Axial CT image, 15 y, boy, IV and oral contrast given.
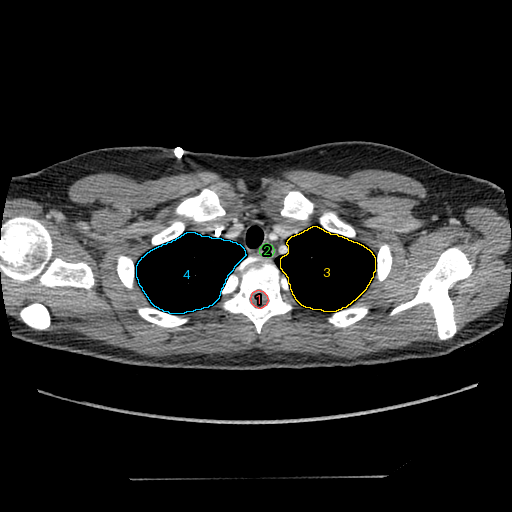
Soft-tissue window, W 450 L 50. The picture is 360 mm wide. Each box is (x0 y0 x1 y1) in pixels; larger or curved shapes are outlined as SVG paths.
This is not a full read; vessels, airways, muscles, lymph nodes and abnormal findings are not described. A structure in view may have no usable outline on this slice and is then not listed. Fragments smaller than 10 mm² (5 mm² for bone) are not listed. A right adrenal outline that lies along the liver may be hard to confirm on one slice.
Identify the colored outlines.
1: spinal canal
2: esophagus
3: left lung
4: right lung
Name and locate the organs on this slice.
- Right lung: outline M186 232L236 242L244 248L246 255L227 276L219 298L212 305L184 313H169L150 302L138 283L136 265L150 250Z
- Spinal canal: outline M256 290L263 291L268 298L266 305L261 308L254 306L250 300L252 292Z
- Esophagus: (259 243 274 257)
- Left lung: outline M312 226L357 242L375 257V271L366 289L346 307L336 311L301 305L292 294L288 278L280 268V258L288 252L287 240Z
- Skeleton: outline M18 217L35 220L41 224L47 231L52 244L51 254L44 261L45 263L41 270L36 275L25 280H13L1 268L0 246L3 226L8 221Z; outline M34 303L41 304L47 310L49 315V325L46 328L41 329L33 327L25 322L20 315L23 309Z; outline M56 258H59L66 263H84L91 270L94 281L93 284L89 288L77 287L72 285L47 286L42 284L40 278L47 271Z; outline M123 256L130 259L133 263V278L131 287L125 286L118 275V261Z; outline M143 308L155 309L160 312L174 316L178 319H184L185 321L178 326L164 327L144 318L139 312Z; outline M176 222H180L183 225L184 228L180 234L176 237L158 244L152 243V238L154 236L169 228Z; outline M205 189L211 190L217 195L219 204L225 212L223 214L216 215L204 221H197L192 216H188L184 213L182 214L178 212V207L182 202L188 198L198 196Z; (222 275 238 293); outline M265 264L272 265L278 271L279 294L283 300L289 301L291 306L285 313L270 316L262 324L258 332L255 324L246 315L241 312H232L226 309L224 304L240 291L243 276L249 270H259Z with a hole M257 288L262 289L270 300L263 308H255L249 302V296Z; (239 257 255 269); outline M291 191L299 192L312 205L311 211L303 220L285 216L281 213L284 207V199Z; (281 278 287 289); outline M328 213H332L342 223L352 228L355 232L354 235L347 236L341 233L330 231L325 228L320 222V219L325 214Z; outline M358 307H364L366 313L353 323L343 327L337 326L330 321V319L338 312Z; outline M384 245L387 246L389 250L391 256V266L386 277L383 280H380L378 277L377 270V256L380 248Z; outline M450 248H457L462 252L471 264L472 270L467 277L456 280L447 290L453 306L455 332L451 336L442 339L438 334L434 311L429 302L417 303L394 314L392 311L398 306L411 301L417 295L423 278L436 265L440 256Z
- Outer skin contour: outline M347 141L392 146L451 172L481 178L498 187L510 215L511 282L501 323L492 334L446 355L424 359L374 365L236 370L129 365L43 347L24 341L13 332L1 296L0 229L10 187L18 177L104 148L156 146L228 156H266Z